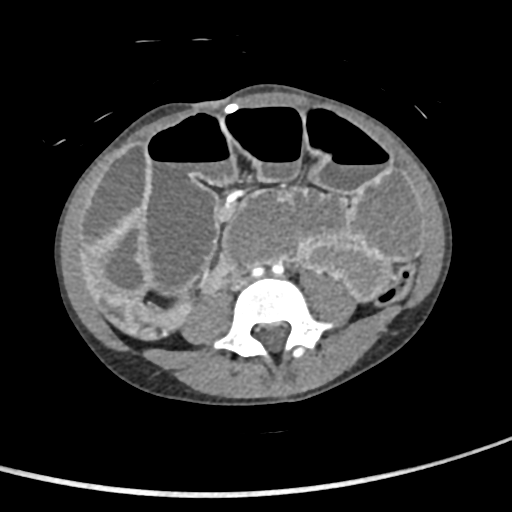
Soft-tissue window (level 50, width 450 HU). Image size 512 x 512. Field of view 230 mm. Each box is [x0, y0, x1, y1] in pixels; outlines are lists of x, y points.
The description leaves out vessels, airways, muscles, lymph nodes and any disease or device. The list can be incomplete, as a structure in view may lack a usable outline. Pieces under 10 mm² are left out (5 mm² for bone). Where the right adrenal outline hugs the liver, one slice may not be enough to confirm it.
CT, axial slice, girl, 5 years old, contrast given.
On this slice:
Small intestine: outline 274,103 302,107 321,105 336,110 370,132 389,150 393,164 408,176 419,200 424,228 420,252 414,258 395,265 389,280 369,299 361,300 334,273 315,270 295,261 275,261 236,273 223,249 226,225 223,219 209,262 186,290 170,296 159,295 153,290 139,295 110,286 83,248 79,235 87,198 107,163 124,147 194,112
Large intestine: outline 81,251 95,273 108,287 131,294 151,308 165,309 181,295 188,294 191,298 191,305 185,317 174,330 156,340 138,339 120,331 103,315 86,286 81,265; outline 220,257 223,257 230,266 223,284 216,291 213,292 201,291 201,285 214,269; outline 408,262 413,262 415,264 416,269 410,288 407,293 400,299 387,305 374,305 373,301 376,295 393,281 399,269
Bones: outline 265,278 283,280 295,286 301,293 311,318 331,326 320,333 312,348 294,345 286,349 291,331 291,325 286,320 255,323 251,327 249,333 262,345 265,355 242,356 224,347 216,348 214,344 225,337 232,327 234,309 240,294 251,284
Skin surface: outline 258,85 298,89 357,111 387,128 416,155 435,181 449,217 451,256 444,283 424,322 400,348 355,377 319,394 297,401 263,405 212,405 154,395 128,383 109,369 83,339 66,310 58,286 54,255 62,210 74,185 92,161 146,113 173,104 207,104